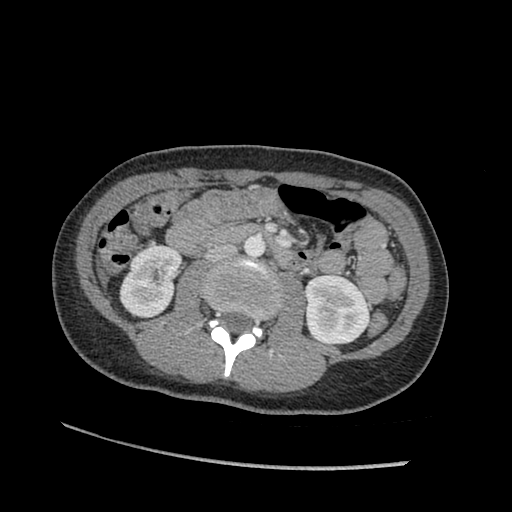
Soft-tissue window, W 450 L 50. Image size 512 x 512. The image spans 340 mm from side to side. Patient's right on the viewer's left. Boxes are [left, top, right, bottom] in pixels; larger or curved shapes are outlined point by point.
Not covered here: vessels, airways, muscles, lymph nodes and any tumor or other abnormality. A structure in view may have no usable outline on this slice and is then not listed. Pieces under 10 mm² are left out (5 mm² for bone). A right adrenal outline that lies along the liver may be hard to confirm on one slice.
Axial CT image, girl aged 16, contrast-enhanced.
On this slice:
Duodenum: outline 248,223 255,223 260,225 273,237 281,247 291,252 292,258 288,267 284,267 276,261 268,243 259,232 254,232 239,241 213,245 210,247 204,246 207,239 214,232 223,228; 5.7 cm²
Small intestine: outline 278,183 308,187 353,200 384,226 389,236 386,249 393,256 393,264 386,277 384,295 377,304 367,300 355,281 358,255 354,249 347,253 342,274 298,272 295,269 296,251 316,246 323,235 321,228 312,223 298,223 278,215 235,219 214,227 206,235 196,257 183,253 165,240 166,229 175,213 201,192 209,189 247,190; 51.4 cm²
Large intestine: outline 173,189 191,189 194,192 188,200 171,213 162,227 154,227 149,235 138,240 142,246 132,256 124,270 115,276 108,274 100,261 97,245 98,236 107,221 119,210 131,206 146,196; [367, 312, 388, 338]; [387, 266, 406, 301]; 20.5 cm²
Right kidney: outline 158,245 176,249 181,257 181,262 172,278 173,293 166,307 155,315 140,317 124,306 120,298 120,287 124,277 131,271 130,263 134,257 142,250; 14.1 cm²
Left kidney: outline 325,275 339,276 353,284 362,294 367,306 369,315 367,325 357,337 346,343 319,341 308,328 306,320 308,300 305,288 313,278; 15.8 cm²
Bones: outline 213,320 217,321 216,325 214,326 215,327 222,327 228,333 229,340 232,344 234,344 240,336 245,333 250,333 255,338 255,343 250,348 242,350 235,357 230,373 227,376 224,375 225,354 223,347 214,341 211,337 211,331 213,328 210,326 209,323; [252, 327, 261, 336]
Skin surface: outline 212,144 256,144 330,152 383,168 399,177 414,192 441,246 449,292 437,346 424,370 408,387 385,401 353,413 265,415 221,403 179,399 123,385 93,368 76,352 61,327 52,290 54,248 65,219 103,176 126,160 165,148